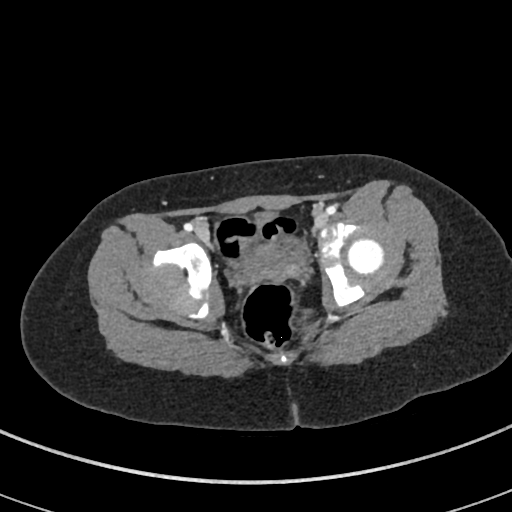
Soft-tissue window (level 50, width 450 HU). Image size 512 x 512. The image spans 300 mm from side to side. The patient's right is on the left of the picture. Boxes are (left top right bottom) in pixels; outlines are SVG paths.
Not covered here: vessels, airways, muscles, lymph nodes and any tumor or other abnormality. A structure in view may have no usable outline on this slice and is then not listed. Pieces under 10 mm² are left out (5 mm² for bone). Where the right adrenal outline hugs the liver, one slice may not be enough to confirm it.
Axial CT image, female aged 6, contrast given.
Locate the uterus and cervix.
Outline M293 263L299 265L302 269V274L297 279L272 281L263 280L260 277V274L263 270L268 269L273 271H279Z.
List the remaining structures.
Small intestine: outline M266 210H277L284 216L293 217L299 223L312 255L308 264L291 262L280 269L262 268L243 272L225 263L213 239L214 223L224 216L236 214L246 215L252 221L255 212Z
Rectum: outline M261 282L285 284L293 290L297 298V310L293 319L296 329L295 335L290 344L279 351H273L251 342L242 331L240 322L242 301L249 289Z
Left femoral head: outline M361 239L375 240L383 250V260L381 265L376 270L369 273H360L356 271L350 265L348 260V250L350 246L354 242Z
Other bones: outline M186 244H196L203 250L211 270L209 284L201 291L198 298H195L190 294L188 271L184 267H181L175 263H162L159 265L154 263V257L158 251L169 250Z; (195 305 207 317); (322 231 325 235); outline M340 224L350 225L354 228L344 238L343 243L339 249V254L336 257L328 255L327 256L324 254L323 248L325 244L331 242L334 239L335 236L333 231Z; outline M336 264H339L342 267L343 273L347 279L348 284L351 286L360 287L363 292V294L359 298L344 305H340L336 301L334 297V288L326 272L328 268Z
Outer skin contour: outline M327 154H373L399 160L458 192L492 224L510 247L509 359L477 379L421 397L374 419L332 429L269 432L196 429L123 419L69 400L33 368L24 351L20 333V315L26 292L52 252L106 197L130 184L157 176L256 160Z